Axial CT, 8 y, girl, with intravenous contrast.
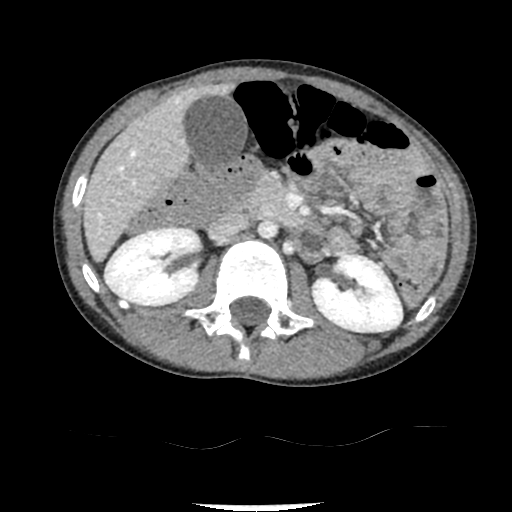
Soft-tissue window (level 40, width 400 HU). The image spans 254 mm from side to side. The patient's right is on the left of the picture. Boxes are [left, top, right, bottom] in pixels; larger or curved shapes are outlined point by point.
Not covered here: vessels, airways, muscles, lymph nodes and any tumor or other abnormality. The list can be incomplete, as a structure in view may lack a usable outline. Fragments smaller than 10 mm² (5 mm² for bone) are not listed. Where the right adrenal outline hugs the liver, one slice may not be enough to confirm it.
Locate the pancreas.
Outline 271,171 276,172 285,184 285,191 282,200 285,207 288,210 297,212 305,218 305,221 295,228 266,219 258,212 252,202 252,194 259,181.
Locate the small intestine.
Outline 371,117 397,124 427,161 441,186 448,216 448,243 443,271 432,287 411,283 385,264 380,253 387,237 380,219 364,218 342,205 320,204 307,199 298,190 286,167 285,161 292,154 312,149 326,138 360,137.
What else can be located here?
Liver: outline 208,84 230,84 232,88 228,92 199,93 185,103 179,117 186,150 184,162 134,213 104,259 99,264 95,263 84,234 83,208 88,183 98,159 127,126 147,111 178,92
Right kidney: outline 158,228 188,228 197,234 202,249 183,254 165,267 165,271 170,274 200,258 197,284 190,293 172,303 158,306 131,303 116,295 107,285 104,279 106,263 126,240
Large intestine: outline 243,152 258,157 265,171 249,196 235,202 228,212 198,228 158,226 125,235 125,229 141,207 169,176 189,160 207,168 222,168 233,163; outline 246,79 311,84 364,109 367,125 358,136 327,136 312,147 297,149 284,159 272,161 259,149 243,109 232,96 235,85; outline 395,278 398,278 416,287 422,285 426,286 429,289 429,293 415,308 410,311 406,311 402,299 393,283 393,280
Gallbladder: outline 206,94 229,96 239,106 247,123 247,132 241,150 234,160 225,165 207,166 195,161 182,133 181,120 185,108 193,99
Spinal canal: [230, 296, 270, 325]
Duodenum: [233, 199, 258, 222]; [292, 222, 328, 263]
Left kidney: outline 350,253 369,258 389,278 403,308 401,322 393,329 375,333 350,331 332,323 315,306 311,288 313,282 320,277 334,281 342,292 356,288 354,278 343,277 335,270 338,259
Bones: [72, 176, 86, 205]; [82, 264, 99, 291]; outline 246,241 261,242 275,251 284,268 288,307 293,313 311,319 313,323 310,326 301,327 290,334 276,334 273,338 262,335 268,326 271,306 263,298 254,295 237,297 228,306 231,316 229,321 241,334 239,340 228,333 218,334 214,330 209,334 202,319 186,314 188,310 198,310 213,303 223,257 235,244; [239, 345, 249, 359]; [416, 298, 434, 320]
Skin surface: outline 248,59 306,64 367,86 429,132 453,159 467,183 475,210 476,243 465,291 439,332 414,354 389,369 352,381 318,386 178,375 145,363 104,338 82,316 66,290 54,247 54,203 68,159 88,128 117,100 140,86 201,66